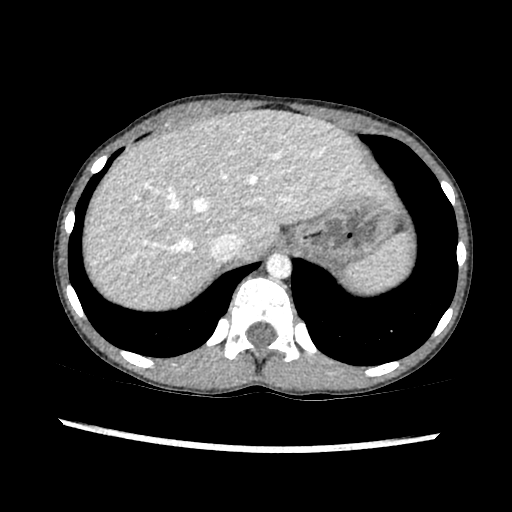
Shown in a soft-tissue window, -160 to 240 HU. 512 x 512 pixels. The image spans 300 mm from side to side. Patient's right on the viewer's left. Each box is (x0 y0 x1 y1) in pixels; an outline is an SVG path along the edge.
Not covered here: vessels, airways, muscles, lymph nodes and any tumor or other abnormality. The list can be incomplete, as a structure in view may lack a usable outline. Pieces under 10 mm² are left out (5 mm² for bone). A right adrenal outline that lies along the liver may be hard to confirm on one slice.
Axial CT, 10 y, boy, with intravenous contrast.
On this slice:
Right lung: outline M103 170L83 214L81 263L91 287L106 302L144 314L175 312L191 304L227 272L255 265L237 282L225 312L200 345L177 355H145L111 343L88 318L70 280L68 245L78 201L91 178Z
Liver: outline M251 110L297 114L342 130L357 145L364 164L383 185L398 211L375 197L350 196L309 219L282 223L270 245L246 260L235 257L243 245L242 238L236 233H222L208 248L211 257L220 263L219 268L183 299L168 307L136 308L102 293L88 273L85 226L92 200L114 164L132 148L162 134L196 122Z
Spinal canal: (246 321 276 346)
Stomach: outline M355 197L379 201L389 207L397 218L393 231L372 249L346 261L337 262L318 255L289 238L288 231L292 227L316 220L342 201Z
Left lung: outline M363 136L392 138L414 153L431 171L449 201L457 229V278L447 308L418 347L398 359L373 365L347 363L321 351L298 313L292 294L295 259L322 269L348 296L361 300L378 298L399 288L414 272L419 249L416 224L396 183L379 163L371 147L362 140Z
Spleen: outline M400 232L409 233L414 245L413 262L407 275L395 285L375 294L367 295L355 290L343 273L344 267L348 263L368 255Z
Bones: (64 211 74 232); (66 286 82 316); (91 156 106 173); outline M123 351L131 352L142 356L149 359L153 363L151 366L144 368L137 366L130 363L123 357L121 354V352Z; outline M256 278L276 281L283 288L292 312V326L295 327L299 323L305 326L316 350L313 353L304 349L296 341L294 334L293 344L299 355L286 361L285 352L268 347L278 333L271 323L262 319L251 323L244 332L253 347L239 351L232 359L224 355L227 336L211 346L207 344L220 320L225 319L231 324L232 308L240 287L249 279Z; outline M390 362H397L398 366L386 374H382L380 376H371L365 372L370 368Z; (434 309 452 335); (441 181 455 203); (456 242 466 265)
Skin surface: outline M227 92L324 100L366 110L412 133L453 179L463 201L471 236L469 282L451 333L411 373L385 387L356 395H289L263 387L207 396L176 393L149 385L114 367L100 357L74 327L59 294L54 248L60 211L82 167L108 140L149 111L188 96Z